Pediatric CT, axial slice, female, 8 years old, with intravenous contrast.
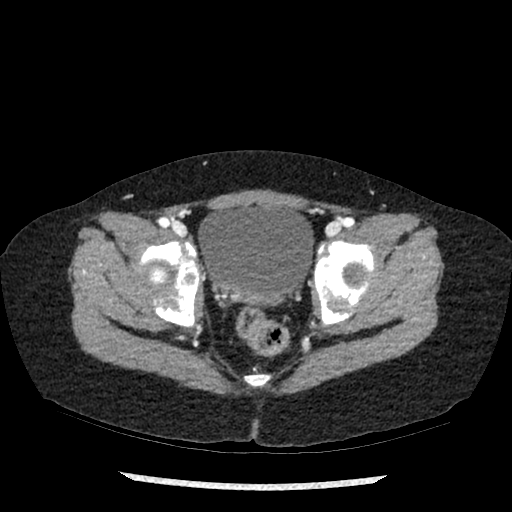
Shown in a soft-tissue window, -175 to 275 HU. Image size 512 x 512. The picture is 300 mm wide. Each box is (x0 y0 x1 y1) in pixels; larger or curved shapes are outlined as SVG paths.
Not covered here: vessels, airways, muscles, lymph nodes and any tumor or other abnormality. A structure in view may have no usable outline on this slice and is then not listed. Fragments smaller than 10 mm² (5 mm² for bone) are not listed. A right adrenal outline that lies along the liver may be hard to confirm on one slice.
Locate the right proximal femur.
At (148 265 170 284).
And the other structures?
Urinary bladder: outline M248 204L289 208L303 215L311 226L313 243L309 268L298 287L287 295L271 296L248 286L215 281L206 271L198 240L200 223L211 212Z
Rectum: (236 307 290 357)
Uterus and cervix: outline M230 286L250 288L265 296L283 298V300L276 307H263L247 304L235 299L231 295L229 290Z
Other bones: outline M169 242L178 243L182 255L187 259L191 257L185 247L186 244H190L195 251L191 259L197 269L199 280L193 302V323L191 325H181L168 321L156 312L158 307L173 310L178 308L176 299L178 291L175 287L178 267L164 259H152L144 263L141 261L142 255L148 247Z; (246 375 267 385); outline M335 241L367 245L373 257V268L368 270L358 262H350L344 266L341 275L346 285L356 289L363 285L366 287L357 302L352 305L342 297L331 295L327 300L329 309L335 313H345L347 316L334 323H325L322 319L320 298L316 290L314 274L318 261L329 254L328 247Z
Skin surface: outline M230 150H278L334 160L478 216L510 236V297L485 367L462 400L433 419L402 428L311 447L272 448L251 443H188L143 435L65 409L40 391L18 349L1 298V250L36 218L79 202L120 180L182 158Z